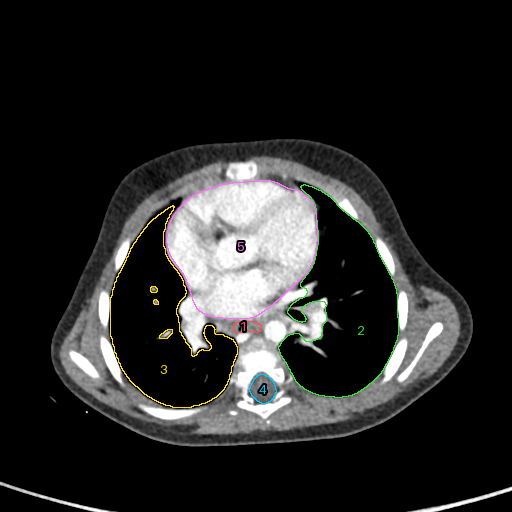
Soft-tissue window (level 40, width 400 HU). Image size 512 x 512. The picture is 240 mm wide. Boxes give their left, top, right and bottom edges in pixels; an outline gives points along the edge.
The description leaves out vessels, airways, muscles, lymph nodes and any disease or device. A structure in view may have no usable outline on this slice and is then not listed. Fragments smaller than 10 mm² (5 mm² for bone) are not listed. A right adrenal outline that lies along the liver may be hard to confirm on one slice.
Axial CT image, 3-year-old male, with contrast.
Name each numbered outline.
1: esophagus
2: left lung
3: right lung
4: spinal canal
5: heart
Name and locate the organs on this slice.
Right lung: outline (172, 205) (174, 207) (163, 232) (163, 245) (186, 290) (176, 309) (179, 330) (193, 356) (199, 350) (211, 347) (203, 333) (206, 325) (212, 325) (216, 334) (233, 339) (237, 346) (224, 389) (211, 400) (191, 407) (172, 407) (144, 394) (122, 370) (110, 336) (110, 297) (116, 277) (143, 229); 29.2 cm²
Heart: outline (258, 180) (270, 180) (299, 190) (312, 201) (317, 228) (313, 261) (290, 289) (258, 315) (250, 318) (206, 315) (196, 308) (186, 280) (168, 252) (166, 236) (170, 220) (189, 197) (200, 191) (226, 183); 35.8 cm²
Esophagus: left=233, top=321, right=261, bottom=332
Spinal canal: left=249, top=374, right=276, bottom=403
Left lung: outline (303, 184) (330, 196) (368, 231) (396, 288) (398, 335) (393, 351) (381, 373) (366, 387) (348, 396) (324, 396) (304, 389) (295, 381) (278, 349) (289, 334) (299, 333) (306, 341) (318, 338) (326, 320) (323, 301) (313, 301) (301, 308) (305, 321) (297, 321) (287, 313) (290, 305) (307, 292) (300, 282) (314, 262) (318, 243) (315, 205) (301, 189); 33.4 cm²
Bones: left=70, top=351, right=97, bottom=377; left=98, top=292, right=109, bottom=325; left=100, top=337, right=121, bottom=381; left=115, top=241, right=128, bottom=268; left=143, top=407, right=195, bottom=419; left=227, top=163, right=256, bottom=180; outline (262, 349) (271, 353) (275, 357) (276, 361) (274, 367) (282, 369) (283, 380) (281, 382) (277, 382) (262, 370) (256, 372) (247, 384) (245, 391) (246, 395) (252, 400) (250, 403) (255, 406) (269, 403) (272, 404) (281, 398) (289, 398) (290, 400) (264, 418) (258, 413) (242, 408) (238, 405) (238, 403) (244, 399) (244, 388) (236, 382) (238, 378) (237, 375) (246, 370) (241, 362) (241, 357) (249, 352) (259, 351); left=339, top=199, right=357, bottom=217; left=377, top=240, right=394, bottom=273; left=384, top=339, right=406, bottom=381; left=398, top=292, right=407, bottom=328; outline (437, 322) (439, 322) (442, 325) (442, 330) (428, 343) (411, 371) (403, 380) (400, 381) (398, 377) (414, 360) (430, 328)
Skin surface: outline (275, 138) (307, 139) (335, 146) (358, 158) (379, 178) (418, 250) (457, 290) (469, 309) (471, 335) (458, 362) (431, 389) (387, 420) (357, 433) (328, 439) (231, 446) (173, 445) (141, 435) (87, 405) (60, 379) (52, 360) (52, 340) (118, 185) (142, 163) (172, 150) (203, 143)